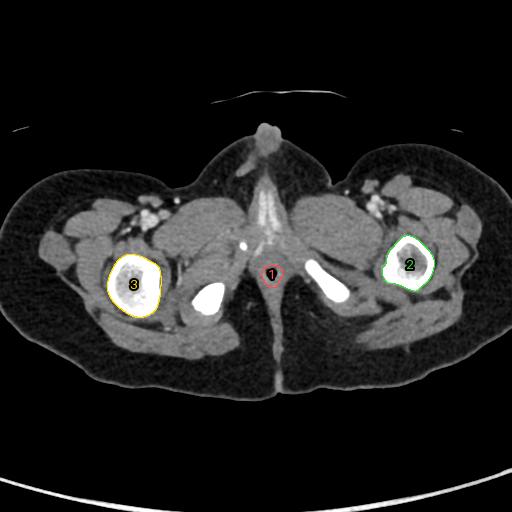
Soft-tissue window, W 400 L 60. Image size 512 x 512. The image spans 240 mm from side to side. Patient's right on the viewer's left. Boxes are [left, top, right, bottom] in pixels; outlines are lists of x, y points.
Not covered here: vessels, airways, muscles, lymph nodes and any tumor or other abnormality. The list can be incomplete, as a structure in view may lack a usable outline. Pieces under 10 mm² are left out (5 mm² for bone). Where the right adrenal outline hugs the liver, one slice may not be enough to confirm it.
CT, axial slice, boy aged 2, with contrast.
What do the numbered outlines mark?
1: rectum
2: left proximal femur
3: right proximal femur
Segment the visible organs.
| Label | Position |
|---|---|
| Rectum | [261, 264, 282, 287] |
| Right proximal femur | outline 126,254 142,256 155,263 160,270 161,285 157,307 152,313 143,317 135,317 123,311 112,301 107,291 108,277 114,264 |
| Left proximal femur | [382, 235, 434, 291] |
| Other bones | [193, 283, 223, 314]; outline 310,260 316,262 326,273 340,282 347,289 348,295 345,299 342,301 335,301 326,295 306,268 306,264 |
| Skin surface | outline 264,127 279,131 314,156 325,166 334,182 344,178 356,161 372,150 392,144 427,144 464,158 510,190 510,333 452,365 396,387 323,389 255,401 236,401 164,389 122,387 99,381 27,339 1,319 1,215 31,186 58,172 80,168 137,172 173,187 185,186 194,181 229,144 |